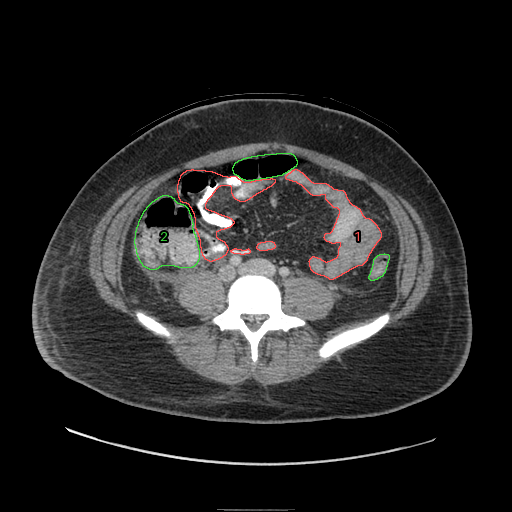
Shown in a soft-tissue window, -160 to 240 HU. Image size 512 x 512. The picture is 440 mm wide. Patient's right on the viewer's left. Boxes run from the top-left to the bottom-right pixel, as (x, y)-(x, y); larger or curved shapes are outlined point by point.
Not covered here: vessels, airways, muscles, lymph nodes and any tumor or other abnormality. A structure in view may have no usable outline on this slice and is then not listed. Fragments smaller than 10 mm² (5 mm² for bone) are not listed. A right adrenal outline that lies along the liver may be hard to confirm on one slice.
CT, axial slice, boy, 15 years old, with intravenous and oral contrast.
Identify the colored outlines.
1: small intestine
2: large intestine
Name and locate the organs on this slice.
Large intestine at outline (162, 195) (171, 196) (189, 210) (199, 249) (199, 259) (192, 267) (162, 265) (156, 269) (149, 269) (142, 265) (137, 256) (134, 238) (138, 221) (146, 207); outline (276, 153) (293, 154) (297, 160) (296, 166) (282, 175) (253, 180) (242, 179) (233, 173) (232, 167) (238, 160) (251, 156); outline (384, 253) (389, 255) (385, 272) (382, 276) (377, 279) (370, 280) (368, 276) (372, 267) (373, 259) (377, 255). The small intestine is at outline (191, 169) (212, 171) (228, 177) (236, 176) (244, 182) (275, 179) (271, 186) (245, 201) (235, 199) (229, 185) (219, 186) (207, 200) (205, 204) (207, 209) (234, 221) (230, 227) (216, 232) (216, 236) (225, 242) (228, 250) (225, 255) (212, 261) (205, 259) (202, 255) (191, 208) (178, 197) (177, 184) (180, 175); (230, 248)-(250, 254); outline (265, 241) (274, 242) (275, 247) (267, 250) (259, 250) (256, 248) (258, 243); outline (294, 169) (302, 172) (314, 183) (326, 183) (334, 189) (343, 190) (349, 201) (377, 225) (381, 237) (362, 265) (333, 279) (310, 269) (308, 261) (312, 256) (326, 262) (338, 254) (340, 243) (331, 243) (323, 237) (325, 233) (332, 230) (339, 210) (325, 199) (324, 194) (312, 195) (300, 184) (286, 179) (285, 176). Bones at outline (139, 313) (151, 318) (160, 324) (168, 332) (169, 335) (156, 332) (146, 326) (139, 319) (137, 315); outline (247, 275) (263, 276) (270, 280) (279, 292) (281, 310) (286, 315) (294, 316) (304, 322) (302, 325) (290, 327) (285, 331) (281, 328) (269, 329) (258, 342) (255, 361) (251, 357) (250, 343) (241, 330) (221, 329) (214, 321) (215, 317) (227, 309) (229, 305) (228, 294) (232, 285) (239, 278) with a hole (242, 313) (266, 313) (269, 318) (257, 331) (253, 332) (248, 329) (240, 317); outline (385, 315) (387, 315) (388, 317) (387, 321) (371, 335) (342, 347) (326, 357) (320, 355) (321, 348) (328, 341) (336, 336) (348, 330) (352, 330) (370, 324) (381, 316). Skin surface at outline (257, 96) (295, 98) (331, 106) (369, 120) (392, 136) (438, 189) (463, 245) (471, 311) (471, 344) (467, 359) (455, 380) (439, 393) (408, 407) (373, 417) (303, 420) (297, 423) (210, 421) (117, 401) (66, 377) (41, 356) (32, 329) (36, 277) (56, 227) (87, 180) (133, 138) (178, 112) (217, 100).